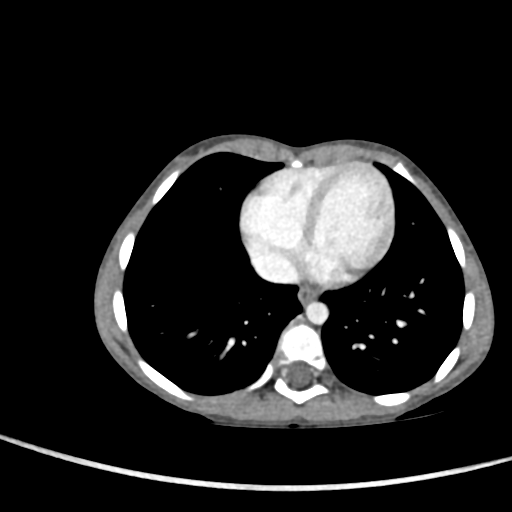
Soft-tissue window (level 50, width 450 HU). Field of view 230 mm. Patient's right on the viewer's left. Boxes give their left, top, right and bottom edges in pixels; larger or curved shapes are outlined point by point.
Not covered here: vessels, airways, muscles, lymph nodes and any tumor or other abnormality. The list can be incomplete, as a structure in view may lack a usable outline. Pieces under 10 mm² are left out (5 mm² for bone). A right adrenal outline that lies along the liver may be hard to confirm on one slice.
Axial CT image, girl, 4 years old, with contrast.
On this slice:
- Vertebral canal: left=286, top=362, right=312, bottom=387
- Right lung: outline (213, 154) (235, 154) (278, 166) (260, 177) (244, 194) (237, 212) (237, 233) (255, 274) (270, 284) (294, 286) (295, 299) (301, 309) (281, 328) (273, 352) (256, 379) (224, 393) (197, 393) (169, 379) (138, 350) (128, 328) (124, 279) (136, 239) (154, 207) (191, 166) with a hole (231, 335) (236, 337) (236, 345) (217, 362) (212, 356)
- Left lung: outline (384, 166) (404, 178) (425, 199) (445, 229) (461, 271) (463, 302) (457, 340) (428, 379) (404, 391) (369, 393) (345, 383) (334, 372) (326, 356) (322, 329) (332, 309) (322, 296) (363, 280) (384, 259) (394, 241) (396, 198) (388, 176) (381, 169) with a hole (397, 317) (408, 323) (403, 330) (393, 323) with a hole (354, 341) (364, 341) (368, 345) (365, 357) (349, 348)
- Heart: outline (348, 161) (373, 166) (389, 185) (393, 230) (382, 256) (354, 280) (334, 286) (275, 282) (262, 277) (252, 264) (240, 229) (241, 211) (247, 196) (264, 178) (284, 168) (323, 167)
- Esophagus: left=299, top=286, right=317, bottom=304
- Bone: left=113, top=291, right=126, bottom=330; left=119, top=233, right=133, bottom=268; outline (140, 361) (144, 362) (154, 369) (191, 399) (183, 399) (171, 394) (160, 387) (144, 373) (139, 364); outline (175, 171) (178, 173) (174, 181) (163, 195) (154, 203) (153, 197) (157, 189); outline (269, 365) (271, 365) (272, 367) (271, 375) (261, 385) (250, 389) (250, 387) (262, 377); outline (278, 379) (281, 379) (289, 389) (297, 392) (307, 390) (315, 385) (323, 386) (327, 391) (315, 395) (301, 403) (297, 403) (280, 393) (275, 388) (275, 384); left=280, top=324, right=324, bottom=369; left=374, top=393, right=409, bottom=406; left=394, top=163, right=413, bottom=181; left=435, top=348, right=459, bottom=381; left=448, top=229, right=465, bottom=266; left=463, top=293, right=474, bottom=329
- Body surface (skin): outline (228, 136) (257, 136) (298, 146) (332, 140) (364, 140) (390, 148) (412, 163) (438, 193) (465, 233) (489, 287) (493, 333) (479, 365) (454, 387) (395, 419) (345, 427) (265, 428) (220, 424) (160, 397) (134, 379) (109, 352) (96, 324) (94, 292) (103, 257) (126, 217) (176, 158) (199, 144)